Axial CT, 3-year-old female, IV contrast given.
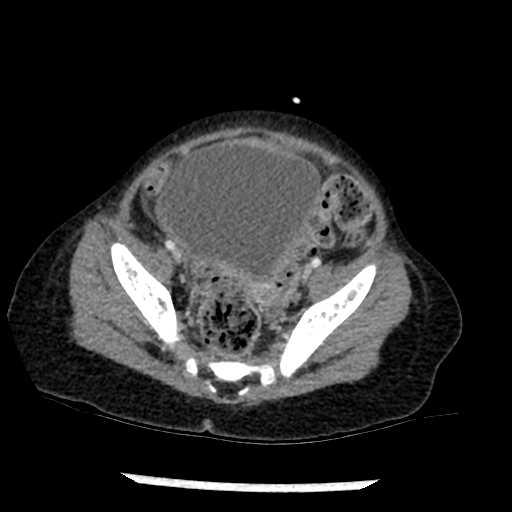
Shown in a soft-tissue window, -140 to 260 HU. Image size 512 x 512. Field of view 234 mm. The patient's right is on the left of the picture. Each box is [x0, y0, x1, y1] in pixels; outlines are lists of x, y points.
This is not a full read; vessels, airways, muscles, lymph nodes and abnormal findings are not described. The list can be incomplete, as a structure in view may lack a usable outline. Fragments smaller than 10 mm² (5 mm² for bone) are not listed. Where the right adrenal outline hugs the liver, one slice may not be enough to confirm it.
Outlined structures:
The small bowel is at outline 163,159 168,160 171,164 169,173 160,188 158,194 153,198 147,199 142,196 140,192 140,185 150,170. Bladder: outline 235,139 259,140 304,158 317,168 320,175 316,198 293,247 276,273 267,279 254,277 231,265 193,260 161,228 156,217 158,197 184,157 203,146. The rectum is at outline 199,264 229,266 243,273 248,280 251,301 262,322 253,347 241,359 226,359 214,355 201,343 198,330 199,287 195,275 195,268. Large bowel at outline 333,172 353,176 371,200 374,215 366,227 365,239 354,247 337,247 324,251 304,268 295,288 278,292 269,282 277,276 295,249 312,215 323,181. The bone is at outline 116,243 125,246 143,268 168,291 175,312 176,335 178,338 172,343 166,342 160,337 120,283 111,257 111,247; [187, 358, 197, 374]; outline 218,362 239,362 247,366 254,367 270,366 273,370 273,380 270,383 267,383 265,385 263,384 261,379 262,375 258,370 253,370 234,380 224,379 219,377 210,366 211,363; [238, 387, 249, 396]; outline 368,267 373,268 373,277 359,305 327,335 298,367 288,376 284,375 280,369 281,357 292,331 304,312 314,304 335,295. The body surface (skin) is at outline 236,109 276,111 305,117 326,126 347,141 380,179 408,240 451,289 459,307 460,332 439,368 426,400 413,413 356,433 302,443 242,443 123,423 85,405 52,396 33,379 12,330 10,303 18,278 36,249 56,228 105,191 159,139 203,116.